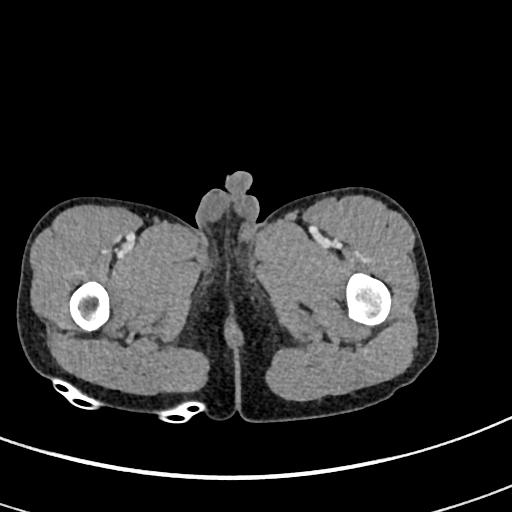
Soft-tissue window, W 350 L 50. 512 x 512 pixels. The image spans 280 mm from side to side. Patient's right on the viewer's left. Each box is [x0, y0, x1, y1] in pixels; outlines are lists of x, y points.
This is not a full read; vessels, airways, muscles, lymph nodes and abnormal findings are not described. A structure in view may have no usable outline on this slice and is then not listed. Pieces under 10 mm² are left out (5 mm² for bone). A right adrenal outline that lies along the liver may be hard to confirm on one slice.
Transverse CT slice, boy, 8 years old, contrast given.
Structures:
The gonads (testes) are at outline 213,189 218,189 225,192 228,195 229,202 222,214 215,221 210,221 202,215 200,211 200,206 204,195; outline 242,195 249,195 257,200 258,214 252,220 243,218 238,214 234,208 234,203; about 3.6 cm² on this slice. The skeleton is at outline 88,282 96,282 99,284 107,293 109,301 109,314 106,320 94,329 85,329 81,327 74,320 70,312 70,299 72,295 76,290; outline 355,274 365,274 374,278 381,282 387,289 390,300 389,310 382,321 369,325 357,321 349,315 346,288 349,280. Outer skin contour at outline 234,174 242,174 248,179 255,198 262,208 269,211 318,192 359,186 383,193 409,215 427,258 437,314 435,353 413,381 388,399 352,413 307,421 254,423 237,412 225,419 212,419 200,401 151,409 132,403 109,403 57,377 44,377 30,364 16,325 20,268 32,229 51,208 72,198 100,196 146,204 186,218 196,210 204,193.